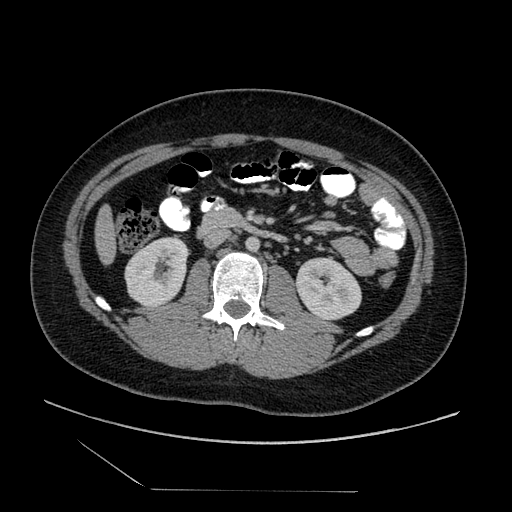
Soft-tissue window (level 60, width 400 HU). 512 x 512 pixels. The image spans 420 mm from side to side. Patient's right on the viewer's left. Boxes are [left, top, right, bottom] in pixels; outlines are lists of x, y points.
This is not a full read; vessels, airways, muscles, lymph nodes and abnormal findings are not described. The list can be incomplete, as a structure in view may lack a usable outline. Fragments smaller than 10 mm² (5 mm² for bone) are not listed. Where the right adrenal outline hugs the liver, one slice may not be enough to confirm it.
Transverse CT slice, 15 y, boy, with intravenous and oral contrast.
Outlined structures:
- Spinal canal: outline 235,299 242,300 249,306 249,310 247,313 239,318 231,316 225,310 225,304 228,301
- Liver: outline 104,204 108,204 110,207 116,246 114,257 107,266 104,265 100,259 95,244 96,221 98,213; about 6.8 cm² on this slice
- Duodenum: outline 229,207 233,208 248,223 253,226 283,235 288,240 282,243 274,239 255,235 240,227 223,227 213,229 200,238 197,237 197,233 203,216 206,212 221,210; about 8.2 cm² on this slice
- Small intestine: outline 191,150 201,150 207,153 214,162 214,170 209,176 201,178 193,190 183,195 182,197 189,209 190,227 186,231 176,231 165,223 159,211 166,192 165,172 181,154; outline 208,193 213,193 220,196 225,200 226,204 222,207 214,209 205,209 201,211 199,209 200,201; outline 283,148 293,149 324,168 331,165 345,167 371,182 391,201 407,229 405,245 397,251 398,261 393,267 360,276 346,265 329,242 333,238 352,236 363,240 372,252 376,249 374,231 378,221 370,207 356,194 329,207 323,200 324,189 319,181 307,191 295,191 277,178 243,184 229,177 230,166 235,162 270,158; about 68.6 cm² on this slice
- Large intestine: outline 129,196 136,196 143,203 153,209 161,220 162,228 154,237 135,250 123,253 118,246 116,216 123,202; outline 390,270 395,270 397,272 397,276 393,284 387,290 385,290 378,283 378,278 379,276; about 14.6 cm² on this slice
- Right kidney: outline 167,236 180,239 188,248 185,275 180,289 170,300 159,306 147,307 128,294 124,270 137,252 152,242; about 23.0 cm² on this slice
- Left kidney: outline 319,257 333,260 357,282 361,292 361,300 357,309 352,313 339,318 323,319 314,315 302,300 296,287 298,272 304,262; about 20.8 cm² on this slice
- Skeleton: [96, 297, 109, 309]; outline 231,253 247,254 256,259 263,276 258,302 259,310 283,324 283,329 257,322 253,325 246,322 239,327 237,337 234,339 234,331 228,323 218,323 216,320 204,316 213,307 212,284 216,267 224,257 with a hole 230,298 242,298 250,305 251,309 243,317 234,319 223,309 223,305; [357, 327, 371, 335]
- Outer skin contour: outline 228,88 286,90 349,106 400,134 418,150 437,175 453,205 463,234 467,261 465,295 459,322 447,349 427,373 408,387 359,411 308,419 270,415 234,405 159,401 86,375 63,359 46,338 32,302 30,257 38,220 60,178 90,145 131,116 173,98